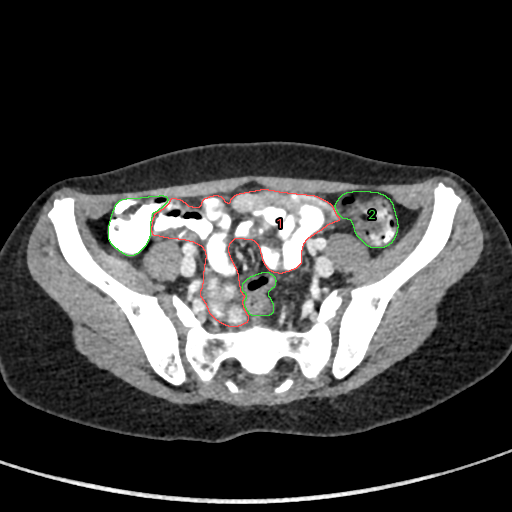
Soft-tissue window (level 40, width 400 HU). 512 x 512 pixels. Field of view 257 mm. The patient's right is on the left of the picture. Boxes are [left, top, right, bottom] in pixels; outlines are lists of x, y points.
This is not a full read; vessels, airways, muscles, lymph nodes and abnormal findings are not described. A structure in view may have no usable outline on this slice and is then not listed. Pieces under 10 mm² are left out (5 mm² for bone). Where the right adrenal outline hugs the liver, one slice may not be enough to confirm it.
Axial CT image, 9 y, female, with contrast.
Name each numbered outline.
1: small intestine
2: large intestine
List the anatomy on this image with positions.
Small intestine: outline 260,189 317,196 332,205 339,220 309,237 302,247 301,263 282,273 266,267 253,240 235,238 228,251 238,273 248,320 238,326 228,326 209,313 200,296 206,257 203,248 192,241 153,235 152,220 171,198 198,207 209,196 221,196 228,203 236,194
Large intestine: [108, 195, 168, 255]; [241, 272, 276, 315]; outline 352,191 378,192 390,199 398,224 396,235 391,243 384,247 370,247 366,245 356,235 351,221 342,218 337,213 334,205 338,198 342,194
Bones: outline 64,198 72,198 74,201 77,230 92,259 127,288 157,299 176,332 184,373 181,383 174,384 156,372 116,301 84,278 64,257 54,225 48,216 54,201; outline 335,290 341,302 335,314 325,322 331,336 330,353 315,377 307,377 294,357 284,355 266,373 259,374 248,371 235,357 227,357 219,363 210,379 203,380 186,356 190,328 182,323 172,301 176,296 210,334 237,333 255,326 282,333 304,333 317,323 320,311; [275, 379, 292, 392]; outline 440,183 451,188 460,199 444,246 394,292 360,362 342,377 336,377 332,367 339,344 341,320 352,300 352,290 384,278 416,248 429,225 433,213 434,190
Skin surface: outline 257,141 317,144 377,160 440,168 467,181 510,233 510,359 475,385 426,413 344,438 252,433 219,443 143,441 89,430 44,415 23,403 1,384 1,241 42,192 68,178 113,170 174,150 215,143